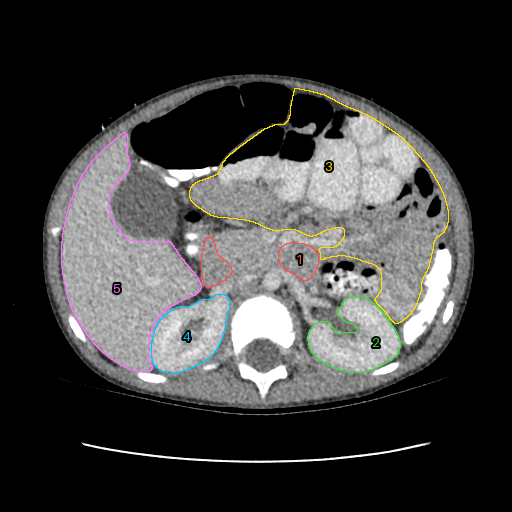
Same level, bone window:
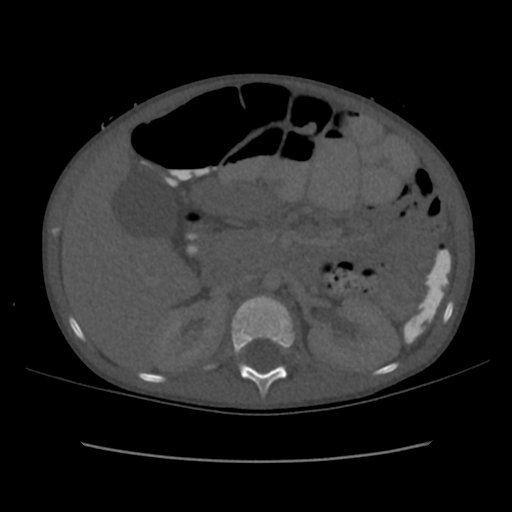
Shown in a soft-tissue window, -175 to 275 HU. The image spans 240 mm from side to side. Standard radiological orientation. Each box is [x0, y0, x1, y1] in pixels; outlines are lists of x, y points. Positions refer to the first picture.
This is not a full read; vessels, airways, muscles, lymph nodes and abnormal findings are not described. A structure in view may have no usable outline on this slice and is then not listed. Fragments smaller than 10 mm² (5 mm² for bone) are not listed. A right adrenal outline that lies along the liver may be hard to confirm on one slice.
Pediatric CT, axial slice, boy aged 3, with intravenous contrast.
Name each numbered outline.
1: duodenum
2: left kidney
3: small intestine
4: right kidney
5: liver
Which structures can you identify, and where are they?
| Label | Position |
|---|---|
| Spinal canal | [245, 338, 280, 370] |
| Liver | outline 123,132 127,134 130,165 108,197 113,222 130,240 170,241 201,284 195,295 167,308 155,321 148,339 152,368 145,372 120,365 92,342 70,307 61,267 63,227 76,185 91,161 |
| Gallbladder | outline 136,171 158,180 173,196 177,207 177,221 175,232 170,238 135,239 116,221 110,205 112,194 129,174 |
| Pancreas | [216, 228, 276, 273] |
| Duodenum | [201, 236, 232, 288]; [278, 242, 318, 280] |
| Small intestine | outline 294,88 324,94 367,114 397,133 426,163 443,192 448,209 447,226 433,243 415,307 398,323 394,323 374,300 381,289 381,274 375,265 344,255 320,259 320,247 333,247 343,237 341,227 312,236 294,229 272,230 244,219 210,215 190,200 192,184 216,174 225,158 258,132 274,124 283,124 288,119 |
| Large intestine | outline 248,80 270,80 290,85 287,117 283,122 260,129 239,144 224,157 216,171 173,187 132,160 129,131 139,121 208,88; [181, 207, 205, 259]; [316, 257, 379, 300]; outline 441,237 448,240 454,253 454,268 449,290 431,329 416,345 408,348 404,345 400,329 418,304 424,280 432,263 436,243 |
| Right kidney | outline 215,294 224,294 229,299 225,328 217,349 205,361 183,371 167,373 159,370 151,358 152,336 159,320 173,308 189,306 |
| Left kidney | outline 356,295 369,299 383,312 399,337 400,347 391,360 378,367 364,372 346,372 320,361 311,352 307,336 311,327 320,321 329,322 339,333 356,332 354,325 337,315 343,301 |
| Bones | [52, 228, 59, 234]; [69, 316, 85, 341]; [138, 372, 165, 383]; [204, 364, 214, 369]; outline 260,295 268,296 286,308 291,318 294,339 289,347 284,348 267,337 257,337 247,343 236,354 231,334 232,319 243,302; outline 240,363 244,363 261,373 265,373 279,365 282,365 285,367 287,374 284,378 278,378 274,380 269,385 265,394 262,396 258,386 254,381 241,376 239,369; [373, 362, 398, 375]; [443, 301, 453, 323] |
| Skin surface | outline 234,73 300,76 370,100 420,132 451,168 471,217 472,278 455,332 442,352 422,370 377,392 344,401 280,409 214,407 163,399 117,386 94,372 68,342 50,304 42,255 46,209 63,171 96,134 131,110 177,90 180,85 |